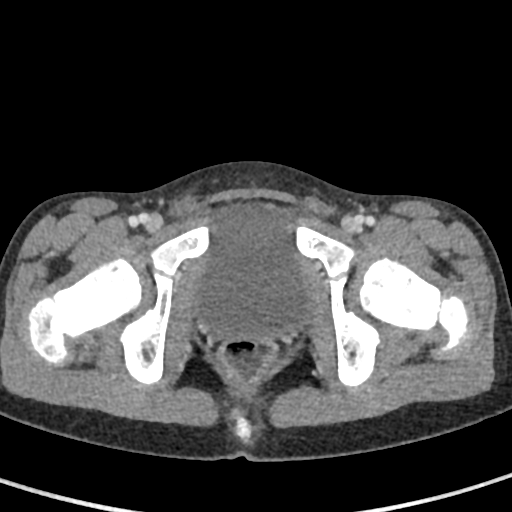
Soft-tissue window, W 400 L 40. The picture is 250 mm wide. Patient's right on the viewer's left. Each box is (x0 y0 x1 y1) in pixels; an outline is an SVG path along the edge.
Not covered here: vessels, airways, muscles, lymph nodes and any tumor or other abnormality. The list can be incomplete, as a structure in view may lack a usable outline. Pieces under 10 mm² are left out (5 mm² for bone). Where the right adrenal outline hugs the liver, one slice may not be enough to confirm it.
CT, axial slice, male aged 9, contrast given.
On this slice:
- Urinary bladder: outline M252 203L277 208L288 218L306 284L305 316L282 336L216 339L204 326L199 312L200 290L211 257L210 225L219 210Z
- Rectum: outline M242 338L267 340L275 344L279 349L261 383L250 395H243L234 388L222 370L217 356L218 347L223 342Z
- Right proximal femur: outline M116 258H123L137 272L142 287L140 304L91 331L76 336L67 335L64 338L67 349L64 360L60 363L45 360L30 340L28 314L32 307Z
- Left proximal femur: outline M380 259L398 262L443 294L455 295L460 299L467 312L468 329L458 346L447 351L441 350V346L448 342L449 333L439 322L428 330L410 329L386 323L364 309L359 296L364 275Z
- Other bones: outline M156 273L171 279L172 285L164 337L162 374L157 381L148 384L137 380L129 372L120 338L129 324L154 308L158 295L154 276Z; outline M198 227L207 228L208 234L207 247L201 254L196 257L184 258L176 267L172 275H168L155 267L152 257L153 252L166 242Z; (239 423 247 434); outline M299 227L309 228L349 248L353 252V255L348 262L347 269L336 276L331 277L328 274L323 262L319 258H312L304 255L297 246V229Z; outline M342 277H345L342 288V301L345 311L352 312L370 325L377 332L379 340L375 347L374 363L370 374L355 386L343 383L338 375V351L331 309L330 280L337 281Z
- Outer skin contour: outline M240 161L282 164L358 192L430 197L453 204L474 218L491 241L510 284V411L451 433L389 449L329 459L279 462L241 459L193 461L140 455L75 441L1 418V250L25 217L41 203L63 194L139 191L201 168Z